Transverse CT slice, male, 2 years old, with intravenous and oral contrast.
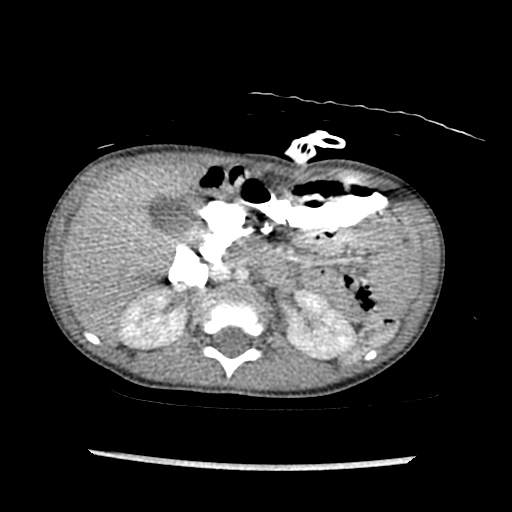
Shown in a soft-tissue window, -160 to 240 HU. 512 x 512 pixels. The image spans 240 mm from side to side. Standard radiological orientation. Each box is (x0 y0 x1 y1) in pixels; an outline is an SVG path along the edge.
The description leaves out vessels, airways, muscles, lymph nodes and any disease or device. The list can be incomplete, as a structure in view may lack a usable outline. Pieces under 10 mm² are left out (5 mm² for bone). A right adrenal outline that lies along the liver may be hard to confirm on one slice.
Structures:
The spinal canal is at (214 326 251 357). The liver is at outline M178 161L199 162L203 170L177 197L153 193L147 203L149 225L175 243L173 264L155 283L137 291L124 304L115 326L118 342L115 345L98 337L79 321L70 302L62 268L70 222L83 198L119 172L137 166Z. Gallbladder at (148 195 204 247). Right kidney at outline M162 284L186 294L190 301L188 321L183 334L172 343L155 348L139 349L124 344L118 336V324L122 312L138 293Z. Left kidney: outline M298 287H306L323 295L329 305L350 323L357 336V342L352 348L331 359L315 360L290 344L285 332V318L279 301L286 299L297 306L294 289Z. The bones are at (85 333 98 343); outline M218 307L225 310H244L249 311L252 315L255 314V322L261 326V331L257 335H252L246 332L240 326L229 324L221 327L214 333H208L204 329L205 324L210 320L212 310H215Z; outline M208 347L215 349L225 357L230 359L241 355L249 349L256 350L259 353V355L254 360L243 361L228 376L223 366L216 358L209 357L204 353V349Z; (366 351 375 358). Skin surface at outline M150 143L274 154L279 160L298 165L320 163L337 156L379 168L405 181L419 193L435 215L445 252L439 296L421 335L403 356L373 377L330 395L305 399L153 389L132 383L95 363L66 337L48 305L42 271L44 235L58 200L84 167L106 153Z.